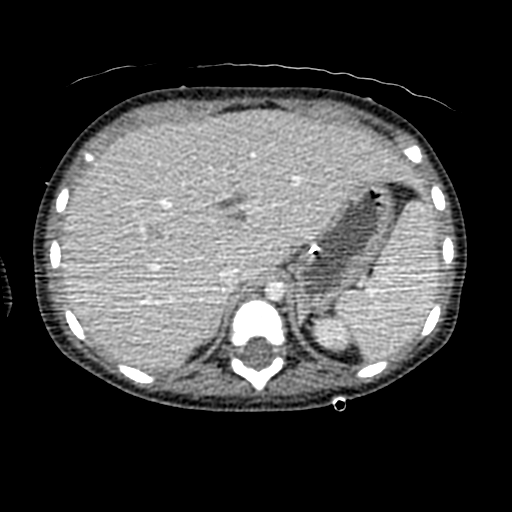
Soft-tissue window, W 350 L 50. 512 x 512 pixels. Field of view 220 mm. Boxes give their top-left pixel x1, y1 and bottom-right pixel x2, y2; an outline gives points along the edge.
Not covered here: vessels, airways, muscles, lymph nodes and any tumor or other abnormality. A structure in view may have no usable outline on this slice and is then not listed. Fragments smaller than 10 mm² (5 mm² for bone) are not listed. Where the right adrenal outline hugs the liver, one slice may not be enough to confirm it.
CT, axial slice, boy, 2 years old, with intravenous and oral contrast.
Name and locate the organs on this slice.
[{"structure": "liver", "location": ["outline [253, 110, 289, 112, 350, 128, 367, 136, 414, 174, 431, 204, 413, 184, 404, 180, 364, 183, 343, 201, 326, 225, 293, 258, 243, 285, 226, 300, 214, 335, 198, 345, 184, 364, 174, 368, 146, 369, 109, 357, 87, 335, 70, 304, 64, 283, 62, 236, 74, 191, 98, 158, 129, 132, 164, 123]"]},
{"structure": "spinal canal", "location": ["x1=242 y1=337 x2=272 y2=369"]},
{"structure": "stomach", "location": ["outline [375, 182, 387, 186, 393, 195, 394, 209, 387, 233, 364, 274, 344, 288, 331, 307, 319, 307, 299, 290, 293, 275, 295, 262, 339, 208, 358, 189]"]},
{"structure": "left adrenal gland", "location": ["x1=294 y1=292 x2=311 y2=326"]},
{"structure": "left kidney", "location": ["x1=311 y1=317 x2=353 y2=352"]},
{"structure": "spleen", "location": ["outline [411, 200, 424, 203, 433, 220, 438, 253, 435, 298, 421, 330, 409, 344, 396, 353, 366, 362, 335, 304, 343, 291, 363, 290, 368, 285, 384, 246]"]},
{"structure": "skeleton", "location": ["x1=50 y1=242 x2=60 y2=267", "x1=56 y1=189 x2=68 y2=211", "x1=66 y1=311 x2=84 y2=338", "x1=120 y1=365 x2=152 y2=382", "x1=232 y1=300 x2=283 y2=345", "outline [278, 357, 282, 361, 281, 367, 269, 377, 260, 389, 254, 386, 245, 377, 237, 373, 232, 366, 232, 361, 234, 359, 237, 359, 247, 368, 251, 368, 258, 372, 269, 367, 273, 361]", "x1=358 y1=362 x2=385 y2=377", "x1=404 y1=146 x2=421 y2=162", "x1=422 y1=306 x2=439 y2=335", "x1=431 y1=186 x2=444 y2=209", "x1=443 y1=238 x2=453 y2=263"]},
{"structure": "outer skin contour", "location": ["outline [197, 85, 317, 86, 344, 90, 390, 108, 421, 133, 455, 190, 463, 217, 467, 250, 457, 318, 449, 337, 434, 354, 385, 387, 333, 405, 295, 411, 220, 412, 173, 407, 136, 397, 83, 369, 59, 349, 38, 309, 32, 263, 36, 216, 55, 168, 80, 133, 116, 104, 151, 90]"]}]